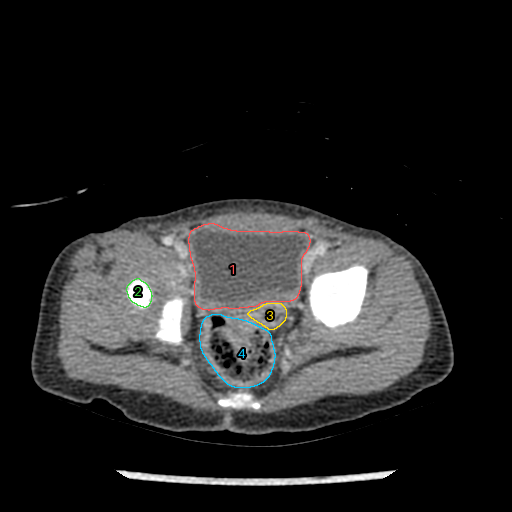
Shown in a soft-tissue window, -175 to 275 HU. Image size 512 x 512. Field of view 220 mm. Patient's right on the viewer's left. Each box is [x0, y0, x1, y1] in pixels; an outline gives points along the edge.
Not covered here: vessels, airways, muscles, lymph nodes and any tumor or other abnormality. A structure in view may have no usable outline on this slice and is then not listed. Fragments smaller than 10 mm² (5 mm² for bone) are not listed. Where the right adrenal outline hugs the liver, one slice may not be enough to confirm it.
Transverse CT slice, boy, younger than 2 years, IV contrast given.
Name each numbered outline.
1: urinary bladder
2: right proximal femur
3: large intestine
4: rectum
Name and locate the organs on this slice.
- Right proximal femur: outline 136,278 139,278 145,282 151,291 151,301 149,305 146,307 137,305 132,302 128,297 126,287 132,280
- Urinary bladder: outline 208,223 237,231 307,233 310,242 301,259 301,286 297,297 290,301 265,301 239,308 208,310 198,307 194,301 195,272 188,237 191,230
- Rectum: outline 211,314 246,320 270,333 275,357 271,372 263,382 250,387 234,387 217,374 202,353 199,341 201,323
- Large intestine: outline 266,303 281,303 286,309 285,320 274,329 268,329 247,314 250,310 255,309
- Other bones: outline 176,298 180,298 183,301 181,317 179,322 181,339 178,343 169,342 156,336 160,329 159,321 162,317 162,311 164,306 167,302; [218, 394, 250, 406]; outline 356,265 362,266 367,271 365,294 360,310 352,321 330,327 316,319 313,314 310,305 310,290 314,279 322,274 346,270
- Outer skin contour: outline 238,198 268,199 304,206 379,232 412,254 431,280 447,321 452,360 443,378 411,399 378,413 314,431 270,435 165,430 137,422 108,405 62,401 40,387 32,370 32,350 42,291 54,261 68,245 83,236 137,218